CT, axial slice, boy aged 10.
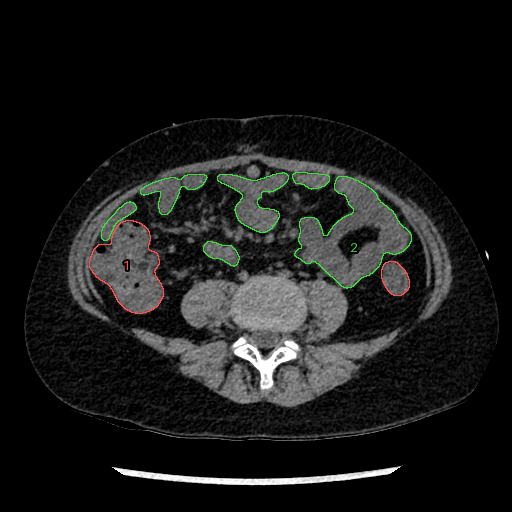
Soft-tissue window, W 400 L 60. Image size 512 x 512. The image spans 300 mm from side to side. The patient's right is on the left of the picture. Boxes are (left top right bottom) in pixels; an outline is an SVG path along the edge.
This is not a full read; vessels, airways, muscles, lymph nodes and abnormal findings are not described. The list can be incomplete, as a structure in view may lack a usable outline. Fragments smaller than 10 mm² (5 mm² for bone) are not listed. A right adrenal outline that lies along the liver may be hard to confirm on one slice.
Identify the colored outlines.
1: large intestine
2: small intestine
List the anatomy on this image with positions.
[{"structure": "small intestine", "location": ["outline M129 201L135 204L136 209L119 220L113 227L109 238L107 240H103L101 238L102 227L119 207Z", "outline M187 174H204L207 177L203 184L195 189H187L182 186L179 190V193L171 210L167 214H161L159 212V191L144 195L140 193L141 188L152 182L169 177H175L180 179Z", "(203 241 239 266)", "outline M282 172L288 175L287 181L273 191H263L261 197L257 200L260 207L274 209L279 213L275 224L265 232L256 231L238 220L234 209L242 195L217 180L219 174H232L256 180Z", "(292 172 329 189)", "outline M338 176L353 178L371 188L411 234V241L403 251L384 253L372 273L347 288L314 261L305 263L294 255L301 247L298 241L301 218H316L326 235L338 220L353 211L346 197L334 189Z"]},
{"structure": "large intestine", "location": ["outline M125 220L139 222L148 229V248L156 252L159 259L154 271L163 288V296L156 307L142 313L125 309L117 301L110 287L96 277L89 267L93 249L98 244H109L116 226Z", "(381 261 409 295)"]},
{"structure": "urinary bladder", "location": ["(247 165 259 177)"]},
{"structure": "bones", "location": ["outline M240 338H243L247 344L253 346L258 351L260 357L263 360L268 359L278 348L285 347L286 345L284 343L286 341H292L297 345V349L294 350L296 356L294 358L280 362L271 372V386L268 388H262V378L260 371L249 360L237 355L234 352V344Z"]},
{"structure": "skin surface", "location": ["outline M268 114L326 118L377 136L417 164L451 202L483 259L498 306L495 343L472 390L457 405L410 423L372 433L303 441L176 437L114 419L87 415L62 402L45 385L30 360L24 334V315L38 259L67 203L109 157L151 132L202 118Z"]}]